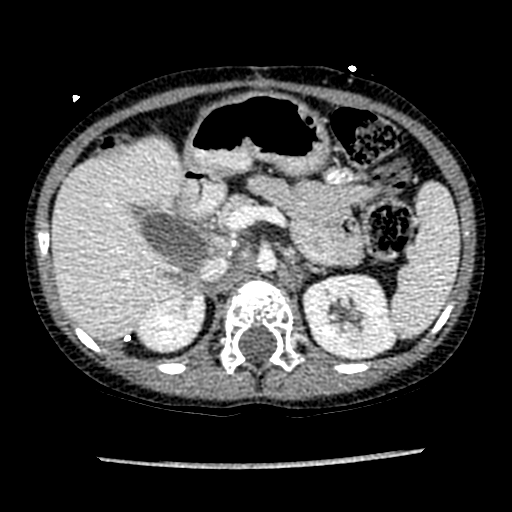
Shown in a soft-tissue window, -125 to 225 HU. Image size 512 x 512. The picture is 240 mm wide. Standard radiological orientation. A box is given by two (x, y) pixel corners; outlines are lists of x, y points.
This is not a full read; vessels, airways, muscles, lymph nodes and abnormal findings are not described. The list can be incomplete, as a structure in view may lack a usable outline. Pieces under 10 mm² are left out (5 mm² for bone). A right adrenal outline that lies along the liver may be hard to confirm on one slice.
Transverse CT slice, 5-year-old female, with intravenous and oral contrast.
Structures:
Spinal canal: (240, 329)-(274, 360)
Liver: outline (144, 138) (157, 138) (168, 144) (179, 162) (180, 183) (171, 204) (140, 207) (128, 219) (146, 247) (183, 278) (139, 316) (125, 339) (102, 341) (88, 333) (76, 320) (56, 284) (52, 210) (60, 184) (77, 164) (108, 156)
Gallbladder: outline (144, 210) (179, 217) (199, 227) (212, 243) (212, 250) (208, 257) (194, 265) (176, 263) (163, 258) (141, 236) (134, 225) (134, 214)
Spleen: outline (429, 180) (437, 180) (446, 188) (456, 208) (460, 228) (458, 264) (451, 290) (434, 320) (416, 335) (405, 337) (394, 326) (390, 303) (400, 268) (416, 242) (420, 226) (417, 197)
Stomach: outline (247, 91) (290, 96) (325, 120) (329, 157) (317, 171) (310, 175) (284, 176) (256, 158) (240, 173) (218, 176) (185, 161) (184, 143) (196, 118) (213, 103)
Pancreas: outline (251, 176) (268, 176) (282, 181) (292, 189) (318, 204) (321, 207) (322, 212) (312, 219) (298, 218) (290, 214) (251, 187) (246, 182)
Duodenum: (180, 168)-(226, 217)
Small intestine: outline (335, 169) (363, 174) (369, 180) (371, 188) (371, 193) (360, 203) (358, 212) (362, 255) (355, 265) (349, 267) (332, 267) (311, 259) (297, 248) (293, 239) (294, 225) (299, 221) (311, 220) (322, 209) (320, 202) (301, 189) (300, 185) (308, 178)
Large intestine: outline (111, 133) (124, 133) (128, 134) (130, 137) (123, 144) (114, 150) (100, 156) (96, 155) (94, 153) (93, 147) (103, 137); outline (348, 105) (358, 106) (380, 114) (393, 124) (397, 130) (391, 147) (368, 165) (355, 165) (330, 131) (329, 125) (334, 115) (341, 108); outline (392, 201) (403, 202) (408, 205) (417, 216) (417, 226) (406, 252) (396, 259) (384, 259) (373, 254) (365, 244) (363, 214) (365, 210) (372, 206); (373, 159)-(411, 193)
Right kidney: outline (181, 290) (196, 291) (205, 302) (203, 321) (194, 337) (182, 347) (170, 351) (159, 351) (145, 346) (137, 336) (137, 327) (141, 317) (151, 307)
Left kidney: outline (348, 274) (364, 274) (374, 279) (385, 297) (396, 339) (374, 357) (349, 359) (324, 350) (314, 339) (304, 314) (302, 297) (308, 287) (325, 278)
Bones: (38, 233)-(49, 253); (76, 329)-(99, 351); (159, 363)-(184, 374); outline (258, 280) (279, 290) (288, 305) (292, 315) (292, 329) (289, 336) (293, 340) (290, 344) (292, 350) (303, 359) (289, 370) (272, 362) (270, 358) (276, 350) (277, 339) (267, 326) (255, 319) (241, 333) (238, 340) (237, 346) (244, 360) (231, 373) (226, 373) (221, 354) (225, 346) (225, 341) (222, 340) (227, 336) (225, 326) (228, 310) (234, 296) (239, 294) (238, 290) (248, 282); (335, 364)-(366, 373); (432, 306)-(452, 331)
Skin surface: outline (293, 64) (335, 68) (393, 90) (423, 112) (446, 135) (469, 167) (484, 210) (485, 260) (477, 306) (460, 344) (441, 367) (421, 381) (369, 401) (335, 408) (165, 406) (125, 395) (91, 379) (65, 356) (48, 333) (28, 284) (24, 254) (26, 209) (32, 187) (45, 161) (64, 136) (89, 113) (114, 96) (152, 78) (201, 67)